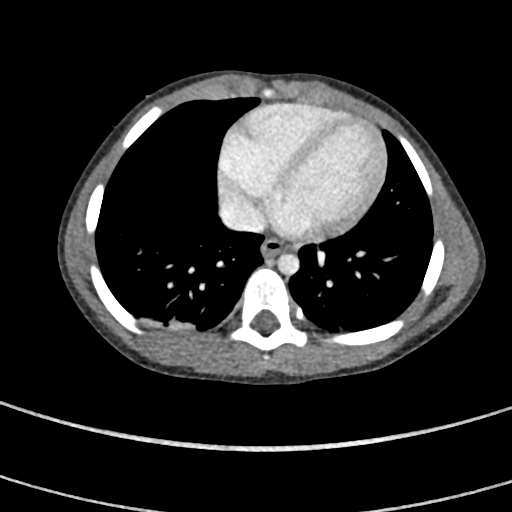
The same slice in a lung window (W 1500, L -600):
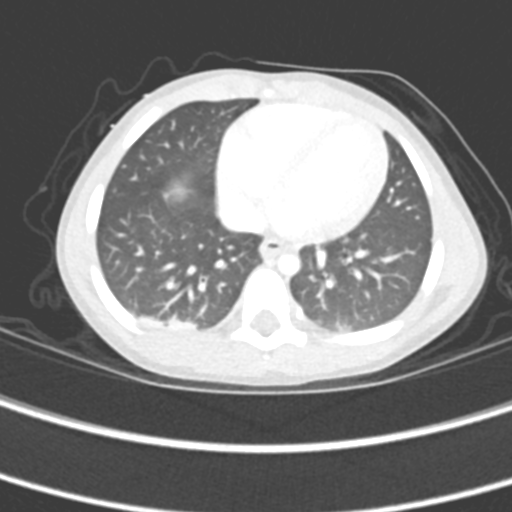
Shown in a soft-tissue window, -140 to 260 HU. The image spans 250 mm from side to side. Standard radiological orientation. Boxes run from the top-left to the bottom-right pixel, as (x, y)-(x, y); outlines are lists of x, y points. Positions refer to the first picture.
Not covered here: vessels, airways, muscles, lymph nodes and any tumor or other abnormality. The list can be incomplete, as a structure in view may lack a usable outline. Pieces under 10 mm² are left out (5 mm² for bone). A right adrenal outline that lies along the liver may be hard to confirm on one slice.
CT, axial slice, male, 4 years old, with contrast.
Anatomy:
[{"structure": "spinal canal", "location": ["(251, 309)-(280, 334)"]},
{"structure": "right lung", "location": ["outline (237, 98) (255, 99) (256, 103) (234, 119) (221, 136) (215, 160) (215, 216) (230, 232) (259, 236) (261, 240) (257, 251) (260, 261) (245, 278) (231, 308) (214, 325) (201, 327) (177, 313) (165, 319) (138, 315) (127, 309) (112, 292) (98, 258) (96, 231) (108, 183) (129, 148) (171, 110) (198, 100) (221, 102) with a hole (175, 183) (184, 187) (186, 193) (182, 198) (169, 196) (166, 199) (164, 193) with a hole (218, 259) (227, 264) (222, 270) (213, 266) with a hole (201, 275) (208, 277) (205, 292) (197, 289) with a hole (172, 276) (178, 286) (167, 290) (163, 285) with a hole (189, 285) (194, 290) (192, 302) (187, 298) (186, 288) with a hole (182, 290) (182, 294) (161, 314) (159, 311) (163, 303)"], "area": "about 56.7 cm² on this slice"},
{"structure": "left lung", "location": ["outline (386, 133) (399, 143) (409, 159) (429, 205) (431, 250) (427, 266) (413, 298) (394, 317) (360, 329) (339, 319) (328, 327) (320, 319) (311, 319) (304, 312) (290, 290) (290, 280) (302, 267) (300, 251) (305, 246) (314, 248) (315, 264) (321, 270) (326, 265) (327, 255) (323, 246) (345, 236) (371, 210) (388, 174) (390, 156) (384, 138) with a hole (359, 247) (369, 253) (349, 264) (341, 262) with a hole (391, 253) (401, 255) (386, 264) (379, 260) with a hole (352, 267) (362, 272) (360, 280) (351, 273) with a hole (368, 267) (382, 275) (380, 290) (377, 280) (366, 271) with a hole (322, 271) (336, 280) (336, 285) (324, 292) (325, 310) (315, 296)"], "area": "about 31.3 cm² on this slice"},
{"structure": "heart", "location": ["outline (266, 103) (294, 103) (347, 112) (365, 118) (379, 130) (386, 158) (383, 180) (372, 201) (353, 224) (329, 235) (292, 240) (271, 233) (233, 229) (223, 223) (218, 212) (222, 143) (229, 129) (241, 117)"], "area": "about 45.7 cm² on this slice"},
{"structure": "esophagus", "location": ["(261, 237)-(283, 255)"]},
{"structure": "skeleton", "location": ["(86, 185)-(103, 231)", "outline (92, 266) (98, 270) (107, 288) (117, 302) (133, 318) (134, 326) (140, 333) (132, 331) (122, 325) (104, 305) (92, 280)", "outline (154, 107) (159, 108) (160, 113) (128, 146) (124, 147) (123, 142) (128, 132) (145, 114)", "outline (261, 269) (269, 269) (275, 272) (283, 282) (288, 297) (290, 323) (296, 330) (306, 336) (305, 343) (302, 346) (286, 342) (271, 349) (261, 349) (246, 341) (232, 337) (232, 334) (243, 325) (242, 313) (246, 287) with a hole (263, 308) (273, 312) (281, 324) (280, 328) (267, 338) (262, 337) (248, 326) (252, 318)", "outline (395, 321) (400, 321) (402, 323) (400, 328) (394, 334) (377, 342) (351, 345) (340, 343) (333, 340) (337, 336) (376, 328)", "outline (401, 137) (409, 143) (423, 164) (430, 180) (431, 193) (428, 193) (426, 190) (401, 142)", "outline (438, 241) (441, 242) (444, 252) (442, 267) (435, 285) (427, 294) (423, 288) (423, 282) (434, 246)"]},
{"structure": "outer skin contour", "location": ["outline (221, 70) (311, 73) (335, 78) (382, 99) (419, 132) (459, 192) (484, 249) (485, 269) (479, 289) (451, 324) (420, 347) (375, 371) (271, 386) (196, 381) (162, 375) (124, 356) (94, 329) (70, 295) (58, 261) (59, 227) (72, 190) (109, 133) (140, 101) (183, 78)"]}]